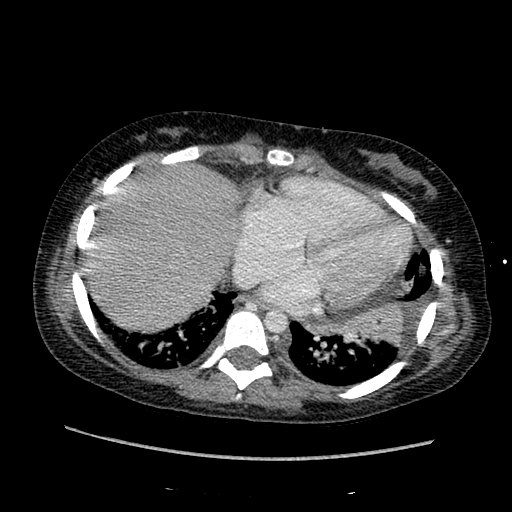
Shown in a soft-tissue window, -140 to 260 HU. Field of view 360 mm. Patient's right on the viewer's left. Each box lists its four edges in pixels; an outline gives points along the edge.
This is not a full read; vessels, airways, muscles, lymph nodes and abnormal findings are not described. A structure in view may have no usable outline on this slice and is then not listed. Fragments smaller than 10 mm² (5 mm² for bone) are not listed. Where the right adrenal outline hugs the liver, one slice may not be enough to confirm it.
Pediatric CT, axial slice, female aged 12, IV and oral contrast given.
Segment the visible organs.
Liver: outline (178, 163) (195, 163) (213, 170) (231, 182) (241, 196) (242, 214) (227, 268) (207, 301) (176, 323) (158, 330) (120, 325) (100, 309) (88, 286) (85, 256) (92, 228) (108, 200) (124, 183) (146, 172); about 98.7 cm² on this slice
Right lung: outline (228, 292) (232, 292) (235, 296) (231, 312) (206, 348) (187, 363) (179, 363) (167, 368) (150, 367) (139, 363) (116, 345) (108, 330) (111, 326) (128, 332) (156, 334) (174, 329) (180, 334) (184, 324) (196, 312) (205, 309) (216, 293); about 20.5 cm² on this slice
Right breast: outline (188, 111) (240, 115) (245, 118) (245, 126) (236, 139) (228, 142) (194, 144) (168, 151) (146, 150) (129, 158) (121, 157) (113, 151) (111, 138) (124, 126) (156, 114); about 21.3 cm² on this slice
Spinal canal: left=231, top=345, right=257, bottom=370
Heart: outline (292, 175) (319, 177) (349, 186) (394, 212) (411, 232) (411, 252) (405, 266) (375, 293) (335, 317) (292, 313) (239, 291) (233, 283) (234, 251) (248, 203) (266, 184); about 95.7 cm² on this slice
Esophagus: left=237, top=295, right=249, bottom=303
Left lung: outline (292, 322) (299, 323) (316, 339) (337, 335) (347, 342) (383, 340) (393, 345) (397, 349) (397, 354) (382, 371) (358, 383) (346, 386) (319, 383) (303, 375) (290, 360) (288, 347) (289, 328); left=404, top=249, right=431, bottom=296; about 26.8 cm² on this slice
Left breast: outline (333, 132) (380, 136) (413, 148) (443, 172) (459, 190) (463, 202) (449, 215) (429, 218) (388, 189) (340, 172) (327, 162) (322, 150) (324, 138); about 32.4 cm² on this slice
Skeleton: outline (74, 273) (77, 273) (86, 290) (87, 300) (98, 338) (89, 329) (76, 303) (72, 287) (72, 277); outline (94, 205) (94, 209) (92, 211) (94, 215) (94, 223) (88, 235) (86, 247) (83, 249) (75, 241) (77, 225) (84, 211) (89, 206); outline (131, 163) (133, 164) (131, 170) (124, 179) (120, 182) (112, 184) (104, 193) (100, 189) (110, 175) (116, 170); outline (194, 147) (197, 148) (198, 155) (193, 159) (177, 161) (171, 164) (166, 164) (162, 162) (162, 160) (169, 154); outline (242, 311) (253, 314) (263, 328) (267, 353) (261, 354) (251, 346) (241, 344) (227, 349) (210, 366) (203, 367) (203, 364) (211, 357) (215, 350) (224, 343) (226, 328) (230, 318) (234, 314); outline (223, 358) (225, 358) (237, 370) (252, 370) (256, 366) (265, 362) (271, 370) (271, 375) (256, 378) (244, 388) (240, 389) (237, 386) (237, 384) (218, 367) (220, 360); left=268, top=150, right=293, bottom=165; outline (399, 362) (404, 363) (395, 376) (377, 389) (356, 398) (345, 398) (340, 395) (353, 387) (377, 376) (392, 365); outline (382, 193) (388, 194) (396, 198) (405, 205) (413, 214) (415, 222) (413, 223) (409, 221) (398, 213) (385, 200); outline (433, 302) (436, 303) (436, 307) (432, 326) (423, 341) (419, 343) (417, 339) (417, 329) (419, 322) (425, 309); left=430, top=249, right=444, bottom=285
Outer skin contour: outline (190, 110) (381, 136) (416, 150) (438, 166) (454, 184) (471, 214) (485, 264) (485, 289) (491, 318) (489, 337) (483, 351) (464, 376) (440, 393) (361, 421) (284, 427) (277, 423) (203, 417) (150, 407) (93, 385) (65, 368) (42, 339) (32, 295) (36, 256) (52, 203) (74, 166) (102, 139) (149, 116)